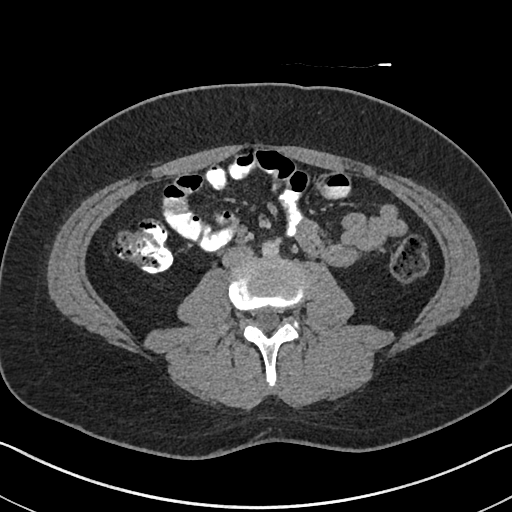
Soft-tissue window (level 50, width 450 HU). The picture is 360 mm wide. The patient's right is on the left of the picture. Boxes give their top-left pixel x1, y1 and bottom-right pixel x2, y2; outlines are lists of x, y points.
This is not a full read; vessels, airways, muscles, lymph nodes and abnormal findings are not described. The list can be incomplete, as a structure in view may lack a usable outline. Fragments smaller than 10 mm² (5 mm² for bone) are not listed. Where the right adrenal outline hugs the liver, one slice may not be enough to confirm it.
Transverse CT slice, 13-year-old boy, contrast given.
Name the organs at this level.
Large intestine, small intestine and spinal canal.
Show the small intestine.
Outline [255, 148, 277, 150, 295, 161, 298, 169, 307, 172, 309, 184, 300, 196, 298, 206, 306, 217, 317, 223, 328, 240, 341, 242, 344, 230, 341, 218, 344, 215, 358, 212, 379, 216, 380, 206, 384, 203, 398, 208, 398, 215, 408, 226, 407, 233, 390, 238, 350, 267, 330, 266, 305, 252, 295, 238, 286, 234, 286, 213, 276, 197, 278, 184, 268, 173, 257, 169, 243, 180, 232, 179, 230, 186, 223, 191, 216, 190, 205, 181, 189, 197, 191, 209, 212, 229, 217, 227, 214, 214, 219, 211, 230, 209, 239, 214, 235, 236, 223, 249, 208, 252, 167, 224, 160, 212, 159, 199, 164, 188, 176, 177, 186, 173, 202, 174, 212, 164, 226, 167, 239, 153]; x1=315 y1=171 x2=351 y2=201.
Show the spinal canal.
At x1=258 y1=309 x2=278 y2=330.
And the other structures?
Large intestine: outline [146, 217, 159, 219, 167, 227, 169, 234, 167, 247, 173, 255, 174, 262, 169, 269, 158, 274, 149, 274, 132, 263, 120, 259, 110, 248, 110, 240, 117, 230, 120, 228, 132, 228, 140, 219]; x1=389 y1=232 x2=430 y2=285
Bones: outline [241, 279, 246, 281, 245, 285, 250, 297, 279, 296, 285, 300, 289, 300, 294, 298, 300, 290, 301, 297, 295, 303, 284, 306, 272, 306, 268, 304, 252, 309, 240, 309, 236, 307, 230, 299, 229, 287, 233, 282, 238, 282]; outline [286, 324, 289, 324, 297, 332, 297, 337, 291, 340, 283, 341, 279, 345, 275, 357, 276, 377, 274, 384, 270, 385, 266, 379, 266, 365, 262, 352, 254, 342, 248, 340, 245, 337, 244, 330, 247, 326, 253, 326, 260, 330, 267, 338, 270, 338]
Skin surface: outline [254, 82, 283, 82, 301, 87, 335, 86, 373, 96, 413, 114, 438, 130, 469, 155, 487, 175, 511, 210, 509, 392, 447, 427, 385, 449, 338, 451, 274, 441, 216, 457, 186, 460, 117, 447, 42, 417, 25, 407, 1, 380, 1, 251, 22, 204, 45, 170, 91, 128, 143, 100, 198, 86]